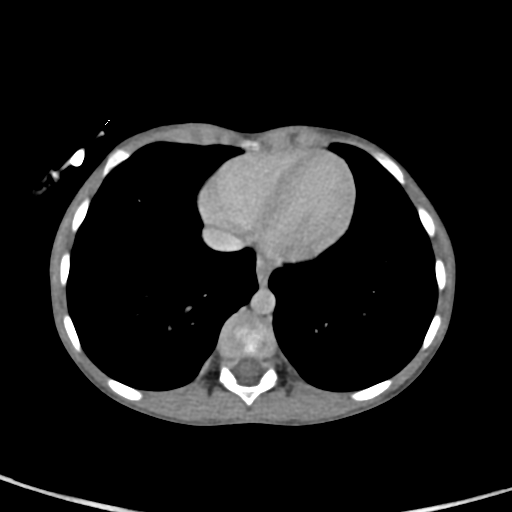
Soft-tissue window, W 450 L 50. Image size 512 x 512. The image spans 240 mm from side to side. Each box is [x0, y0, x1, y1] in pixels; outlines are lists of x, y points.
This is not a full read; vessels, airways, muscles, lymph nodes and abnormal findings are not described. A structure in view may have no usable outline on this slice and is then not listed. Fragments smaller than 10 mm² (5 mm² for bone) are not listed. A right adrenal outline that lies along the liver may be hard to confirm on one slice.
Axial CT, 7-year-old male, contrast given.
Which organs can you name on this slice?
Spinal canal, right lung, left lung, heart and esophagus.
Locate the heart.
Outline 295,147 328,151 339,157 351,174 353,206 347,227 337,239 312,257 284,260 268,255 204,220 198,205 200,191 224,164 252,152; 29.6 cm².
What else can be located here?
Spinal canal: [236, 359, 261, 381]
Right lung: outline 159,142 203,148 229,146 237,150 207,168 197,180 195,208 201,221 199,239 214,252 250,250 255,257 253,271 257,288 249,300 221,324 211,352 190,381 169,389 141,389 111,377 84,350 68,310 68,277 76,235 106,177 141,148; 69.2 cm²
Left lung: outline 333,144 352,146 364,152 401,187 427,235 437,287 431,320 413,356 390,377 346,391 313,385 286,356 274,330 276,295 269,285 275,270 317,260 350,229 356,209 356,181 346,159 331,148; 53.9 cm²
Esophagus: [258, 261, 270, 282]
Bones: [60, 254, 69, 283]; [64, 316, 79, 349]; [72, 200, 87, 229]; [104, 150, 128, 173]; [108, 380, 140, 400]; outline 224,367 228,369 234,377 236,383 240,386 256,386 270,369 273,370 276,378 273,385 270,388 258,394 252,402 248,404 238,394 227,388 220,380 221,371; [242, 140, 257, 149]; [353, 381, 390, 400]; outline 380,155 391,161 398,168 402,174 402,182 380,162 377,157; [419, 209, 434, 235]; [424, 316, 440, 347]; [436, 260, 445, 288]
Skin surface: outline 184,123 204,123 236,131 288,125 328,128 382,152 420,190 449,239 454,281 443,335 419,372 403,388 368,409 321,423 191,425 134,409 105,392 85,372 66,346 56,322 50,270 58,230 79,191 119,145 139,134